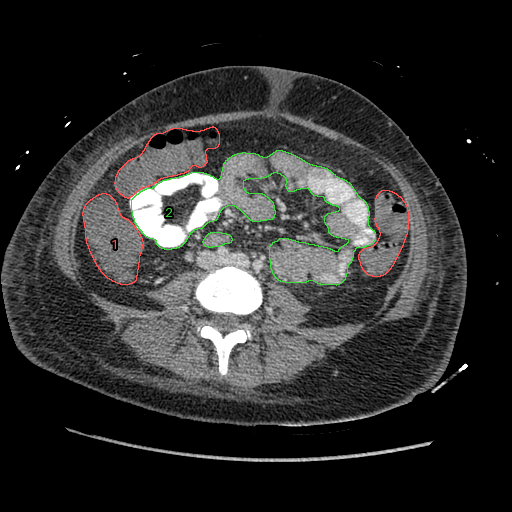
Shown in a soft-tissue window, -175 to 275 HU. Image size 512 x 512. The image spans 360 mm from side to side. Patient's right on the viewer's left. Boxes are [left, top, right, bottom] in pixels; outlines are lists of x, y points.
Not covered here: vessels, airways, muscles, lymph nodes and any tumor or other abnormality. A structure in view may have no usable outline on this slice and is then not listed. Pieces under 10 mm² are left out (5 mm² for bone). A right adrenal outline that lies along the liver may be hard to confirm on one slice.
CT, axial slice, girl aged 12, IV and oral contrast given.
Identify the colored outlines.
1: large intestine
2: small intestine
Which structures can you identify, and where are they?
[{"structure": "small intestine", "location": ["outline 276,150 327,168 349,182 368,206 368,224 375,232 375,240 355,249 341,283 285,282 272,273 269,246 279,238 335,251 348,241 331,235 324,222 324,216 337,211 337,206 326,202 322,196 313,195 307,188 288,191 286,179 276,172 243,181 247,192 262,193 273,202 275,214 272,219 252,221 238,208 228,205 216,220 195,229 181,246 171,249 159,247 134,222 131,199 140,191 162,180 191,172 203,172 218,179 223,163 232,155 245,152 266,157", "outline 210,232 221,232 229,234 232,240 229,243 225,243 219,246 205,246 202,241 205,236"]},
{"structure": "large intestine", "location": ["outline 101,193 109,194 115,200 120,214 134,225 143,241 136,280 129,284 120,284 107,278 96,265 86,243 83,208 90,199", "outline 212,126 219,133 219,144 205,151 207,162 203,166 193,165 184,173 161,178 128,198 115,188 114,182 118,170 128,160 138,156 154,134 172,128 199,131", "outline 381,190 392,191 405,202 408,211 408,229 403,245 391,268 383,275 372,276 362,269 358,254 363,248 372,246 379,237 380,233 374,218 375,198"]},
{"structure": "skeleton", "location": ["outline 226,266 233,266 247,272 258,283 261,302 251,312 246,314 215,312 204,307 196,297 196,289 201,281 209,274", "outline 206,325 217,330 223,338 231,332 239,329 242,329 244,331 247,330 249,332 250,335 244,342 238,342 231,348 228,356 227,370 224,374 222,374 219,369 219,360 214,343 209,338 202,337 200,334 201,329"]},
{"structure": "outer skin contour", "location": ["outline 223,66 268,66 294,70 328,78 351,88 371,101 402,130 439,180 461,230 467,282 449,368 435,389 394,409 347,423 300,428 221,425 168,417 112,399 39,367 19,349 1,295 1,259 42,181 81,138 133,99 181,76"]}]